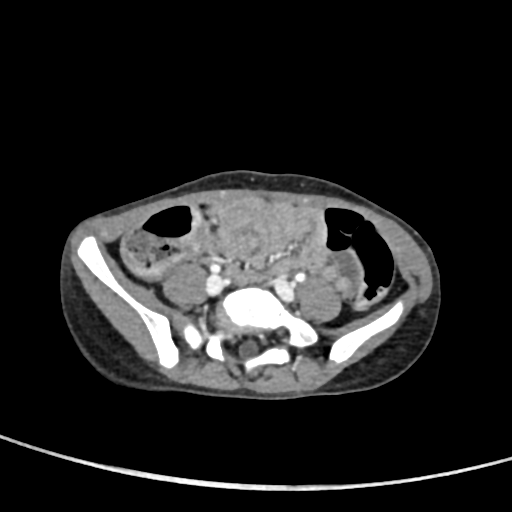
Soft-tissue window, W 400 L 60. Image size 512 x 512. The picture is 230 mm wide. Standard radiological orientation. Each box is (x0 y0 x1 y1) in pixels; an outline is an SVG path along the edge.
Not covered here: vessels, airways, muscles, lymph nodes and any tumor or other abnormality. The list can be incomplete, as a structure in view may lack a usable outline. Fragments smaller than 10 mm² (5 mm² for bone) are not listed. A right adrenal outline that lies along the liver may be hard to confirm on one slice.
CT, axial slice, 4 y, girl, with contrast.
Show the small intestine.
Outline M234 196L265 197L318 206L324 226L323 247L332 254H352L359 262L361 274L352 295L348 299L341 297L325 277L310 271H293L248 285H237L223 275L232 259L204 251L197 236L214 215L211 203Z; 20.4 cm².
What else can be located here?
- Large intestine: outline M183 202H200L211 208V216L195 237L199 245L198 253L178 263L158 281H146L135 276L120 255L123 234L134 222L147 214Z; outline M328 206L348 207L365 215L375 224L393 252L396 270L389 291L367 311L358 312L351 305L362 281L363 268L360 260L350 251H330L324 244L326 236L324 208Z; 18.5 cm²
- Bones: outline M90 236L95 239L103 260L117 283L138 303L167 319L171 339L178 352V360L173 366L168 368L160 363L151 334L137 310L104 283L78 255L77 251L80 244L85 238Z; (184 325 201 348); (206 334 223 360); outline M245 288H259L268 291L292 316L309 325L315 332L316 340L307 345L298 346L290 343L291 333L284 325L275 328H264L249 325L239 326L234 323L226 313L223 302L229 294Z; outline M273 348L284 349L288 355L287 361L280 364H258L249 369L246 367L247 361L256 358Z; outline M398 302H401L402 310L399 317L394 323L371 335L359 345L345 360L336 362L330 359L332 346L337 340L342 336L376 320L389 311Z
- Skin surface: outline M232 170L302 174L332 182L393 214L419 234L437 265L439 312L427 346L407 370L383 385L352 393L292 399H236L130 389L105 379L89 365L70 336L61 307L60 263L70 233L83 220L104 210L159 194L209 174Z